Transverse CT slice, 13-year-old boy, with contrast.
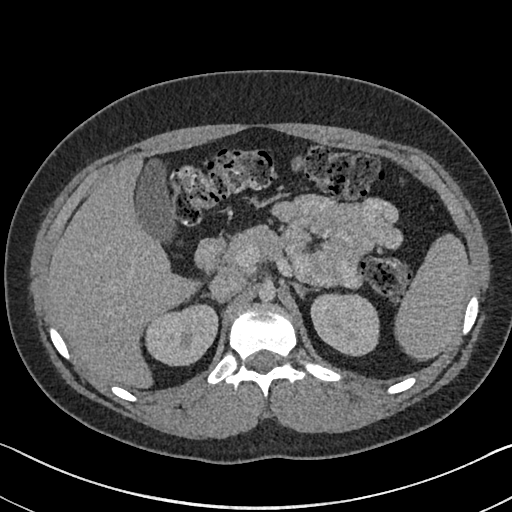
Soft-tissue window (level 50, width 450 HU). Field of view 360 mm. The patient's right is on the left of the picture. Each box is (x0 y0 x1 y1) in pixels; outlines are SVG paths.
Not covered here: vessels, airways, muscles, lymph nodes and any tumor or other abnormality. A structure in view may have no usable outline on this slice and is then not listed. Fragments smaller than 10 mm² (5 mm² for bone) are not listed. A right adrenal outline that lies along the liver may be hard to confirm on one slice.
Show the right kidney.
Outline M194 304H207L217 314V331L206 351L195 362L184 366L167 365L153 357L145 344V333L151 322L161 314L180 312Z.
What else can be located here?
Spinal canal: (253 350 274 374)
Liver: outline M137 159L142 163L133 186L132 203L139 228L160 245L173 273L200 283L189 299L156 314L139 336L141 355L153 375V383L149 387L117 384L91 371L62 333L49 291L50 261L70 222L103 181Z
Gallbladder: outline M153 157L161 158L167 165L166 180L177 226L175 237L168 245L150 236L142 229L134 204V193L140 175L147 162Z
Spleen: outline M448 233L461 242L468 262V286L463 310L448 345L434 357L416 360L409 357L398 343L396 316L428 250Z
Pancreas: outline M259 224L268 226L276 233L281 244V255L275 259H264L260 248L255 244L250 243L239 247L235 252V261L238 265L245 269V274L242 277H232L219 274L217 272L218 269L224 259L231 239L244 230Z
Duodenum: (194 234 226 277)
Small intestine: outline M300 193L320 194L340 203H357L374 196L388 201L399 211L395 225L403 232L400 246L392 250L375 245L371 253L363 254L355 266V272L363 282L357 289L349 290L342 286L327 289L298 281L293 276L292 265L280 238L288 225L277 219L271 208L273 203L289 202Z with a hole M311 232L324 238L322 248L313 254L305 248L311 241Z
Large intestine: outline M223 146L243 150L269 148L275 154L273 166L278 174L276 179L261 190L244 189L218 203L205 214L198 225L181 224L177 219L169 183L171 169L178 165L194 166Z; outline M312 143L327 145L338 152H368L379 156L385 166L384 181L375 182L368 195L361 200L345 201L330 197L304 176L290 170L288 163L290 158L305 152Z; (357 254 413 305); (398 174 409 187)
Right adrenal gland: (199 292 212 298)
Left adrenal gland: outline M290 280L297 282L303 287L318 288L319 291L316 292L308 290L303 299L297 295L293 287L288 282Z
Left kidney: outline M328 293L359 294L374 305L380 321V336L377 346L371 353L363 356L348 355L331 347L318 336L311 320L310 307L316 297Z
Bones: outline M52 330H54L60 336L65 344L67 356L61 354L56 348L50 333Z; (112 387 134 400); outline M228 355L232 356L235 360V369L232 372L234 374H236L243 367L247 370L264 375L274 368L288 365L294 370L302 372L303 376L300 379H295L293 381L285 377L273 379L267 388V395L264 394L260 386L255 381L250 379L241 380L236 387L224 379H221L215 383H211L208 380V377L216 366Z; (230 312 295 358); outline M308 364L318 365L331 370L336 373L339 377L334 381L320 379L307 369L306 367Z; outline M409 378H412L414 382L407 389L394 393L389 391V388L391 386Z; (464 298 477 331)
Skin surface: outline M231 70L321 72L389 88L440 118L471 150L491 178L511 221L510 337L479 386L437 423L391 443L341 457H274L245 463H209L140 449L88 427L61 409L26 368L8 322L2 292V260L12 218L39 167L76 127L119 98L160 82Z